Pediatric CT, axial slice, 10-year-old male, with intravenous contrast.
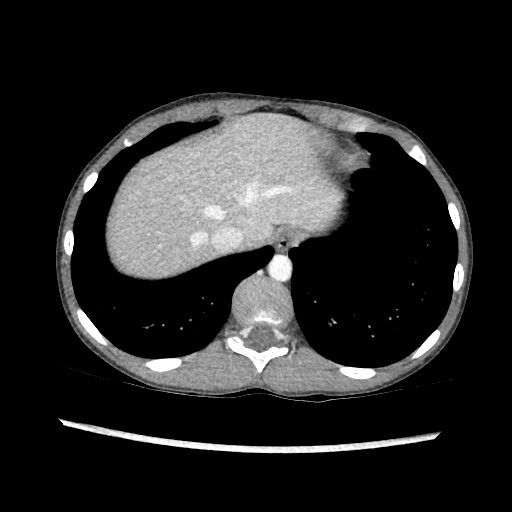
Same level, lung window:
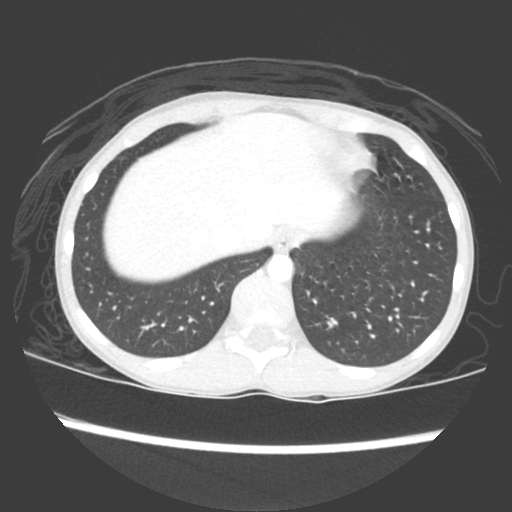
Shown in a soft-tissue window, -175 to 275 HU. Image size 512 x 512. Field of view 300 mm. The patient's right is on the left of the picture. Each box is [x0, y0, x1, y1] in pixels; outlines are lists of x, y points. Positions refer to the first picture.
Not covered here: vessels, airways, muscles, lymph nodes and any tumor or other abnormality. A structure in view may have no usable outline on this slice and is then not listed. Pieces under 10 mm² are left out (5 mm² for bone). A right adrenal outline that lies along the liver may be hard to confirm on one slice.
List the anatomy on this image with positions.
The spinal canal is at outline 258,326 265,326 271,329 275,336 273,344 264,350 260,350 253,347 249,341 250,330. Right lung: outline 177,122 208,125 139,157 123,174 103,222 103,247 110,266 119,276 141,282 161,282 227,256 267,246 273,251 258,269 234,287 229,312 208,343 184,355 143,357 115,345 80,306 72,282 74,221 84,196 97,182 102,169 117,154 155,130. The left lung is at outline 363,132 381,134 394,140 431,175 443,195 457,238 451,297 445,314 411,352 392,363 375,367 339,363 319,353 310,344 294,310 294,262 289,255 303,242 329,238 355,219 352,202 352,195 356,192 355,174 374,168 372,153 359,139. The heart is at outline 313,126 334,130 356,141 366,153 364,162 342,174 332,171 323,159 314,142 311,133 311,128. The esophagus is at outline 282,226 290,227 296,232 296,236 285,249 279,249 276,245 275,239 276,231. The liver is at outline 258,113 285,115 309,124 311,141 343,194 335,222 317,234 291,224 278,223 273,226 267,241 240,251 243,233 237,227 222,226 209,237 211,246 219,254 216,257 157,277 122,270 110,255 107,228 114,202 132,171 160,152 195,144 237,118. Skeleton at [63, 231, 73, 254]; outline 78,310 82,311 93,324 105,340 105,344 100,343 86,331 77,317; [83, 172, 97, 191]; outline 168,358 179,359 181,361 180,364 171,370 163,372 154,371 146,365 147,362 152,360; outline 235,336 243,342 242,344 245,347 257,352 265,351 271,347 285,347 287,348 287,352 282,356 276,356 271,358 259,372 256,369 253,362 247,356 233,351 227,344 228,338 232,338; [253, 310, 280, 324]; outline 341,367 367,368 373,370 375,373 369,378 357,379 343,374 340,371; [409, 145, 425, 164]; [413, 330, 439, 357]; [448, 203, 460, 228]; [453, 264, 464, 290]. The outer skin contour is at outline 211,92 319,100 352,106 403,126 426,146 463,203 471,241 471,272 452,333 423,366 393,385 357,397 279,397 255,389 206,397 161,391 136,381 101,358 80,338 64,307 57,265 60,225 76,181 84,169 138,117 175,100.